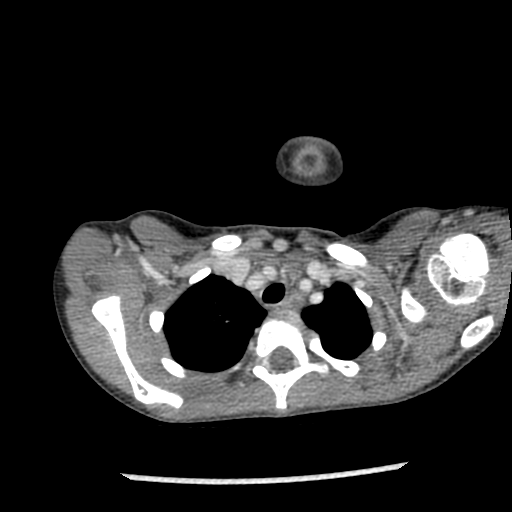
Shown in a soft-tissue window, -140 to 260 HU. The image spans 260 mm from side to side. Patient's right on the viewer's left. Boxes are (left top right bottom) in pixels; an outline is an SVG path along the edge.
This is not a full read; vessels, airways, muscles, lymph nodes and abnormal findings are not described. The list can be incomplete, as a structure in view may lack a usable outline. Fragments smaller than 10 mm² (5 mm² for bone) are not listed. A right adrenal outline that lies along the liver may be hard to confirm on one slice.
Axial CT, 7-year-old female, with intravenous and oral contrast.
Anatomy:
Vertebral canal: (271 349 292 369)
Right lung: outline M210 274L223 276L255 296L278 282L283 285L284 294L279 301L269 305L266 316L235 364L217 372H200L184 367L172 357L163 325L167 309L179 295Z
Left lung: outline M335 284H344L357 297L365 311L371 331V338L367 345L355 356L348 359L329 353L322 344L320 334L302 316L307 308L322 303L327 290Z
Esophagus: (277 302 293 319)
Bone: outline M113 295L119 297V306L126 339V351L134 368L148 383L178 395L182 399L179 407L176 408L164 402L144 403L134 395L132 385L115 352L107 330L92 313V307L97 301Z; (149 311 163 332); (161 357 184 377); (189 267 210 283); (212 235 240 251); outline M271 320H281L297 328L303 340L308 358L307 361L311 364H324L327 366L325 372L312 370L297 379L287 391L285 396L286 406L284 408L276 407L274 391L253 372L255 366L262 365L270 374H284L300 365L292 351L283 345L277 346L265 357L257 354L256 347L260 330L266 322Z; outline M315 337L318 338L321 348L330 357L337 360L354 362L359 368L357 372L352 376H347L336 369L323 357L313 351L310 348V341Z; outline M336 243L343 244L356 250L365 258V265L352 266L349 264H344L333 257L329 253L327 248L328 246Z; (355 287 372 307); (372 331 386 350); outline M404 290H407L409 294L423 307L425 313L419 321H411L402 312L401 297Z; outline M460 234H471L481 241L487 256L488 270L482 277L485 281L483 291L475 300L469 303L454 304L444 299L430 281L427 268L430 258L435 254H441L440 246L445 241Z; outline M488 316H491L493 321V325L490 330L473 345L469 347H464L461 344V338L465 329L473 322Z
Body surface (skin): outline M468 205L494 206L510 215V302L497 335L486 349L438 387L400 403L289 418L165 423L137 413L100 387L77 360L58 321L53 296L56 263L71 234L87 222L156 210L214 226H305L347 233L405 208Z; outline M310 134L327 139L334 145L341 157V169L338 175L330 182L317 186L300 185L288 180L282 175L277 165L278 154L285 143L297 136Z